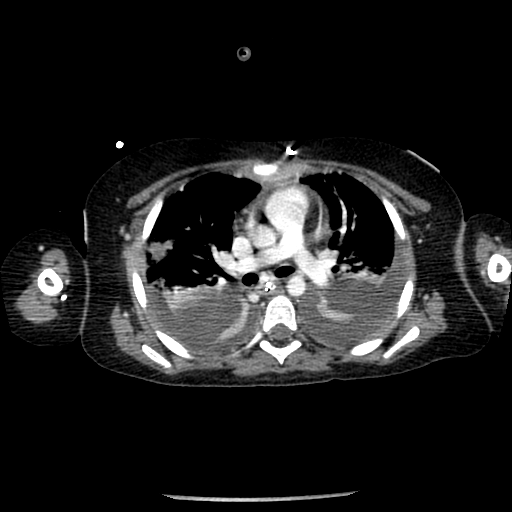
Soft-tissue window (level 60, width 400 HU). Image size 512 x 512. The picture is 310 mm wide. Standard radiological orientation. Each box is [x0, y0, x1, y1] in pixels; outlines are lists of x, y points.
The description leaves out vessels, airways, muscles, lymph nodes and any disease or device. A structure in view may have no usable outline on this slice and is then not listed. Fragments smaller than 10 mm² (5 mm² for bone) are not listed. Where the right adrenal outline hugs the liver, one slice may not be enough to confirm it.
Axial CT, female aged 8, IV contrast given.
Structures:
Spinal canal: [270, 323, 289, 341]
Right lung: outline 211,173 249,180 258,187 254,196 233,212 229,248 219,249 212,242 208,244 218,271 195,284 169,284 163,276 152,277 151,267 173,249 175,242 171,237 160,239 151,235 164,205 173,195 183,192 190,182
Left lung: outline 315,174 345,174 376,196 393,229 393,254 389,264 377,271 360,262 348,262 349,258 340,249 347,228 345,220 335,229 332,227 327,204 306,182 308,177; [330, 232, 339, 246]
Esophagus: [258, 280, 277, 295]
Skeleton: [37, 268, 62, 295]; outline 134,272 139,276 144,288 146,299 145,307 142,307 137,300 133,289 132,274; outline 159,200 161,202 159,212 155,218 148,235 143,239 142,233 145,221 152,208; [142, 345, 170, 367]; outline 157,331 164,333 179,343 186,350 189,357 183,357 178,355 168,348 158,337 156,333; [249, 332, 260, 346]; [254, 165, 276, 176]; outline 263,340 267,341 275,348 282,348 288,346 295,340 297,340 300,343 300,345 290,352 280,363 273,355 264,350 260,346 260,343; [263, 296, 296, 331]; outline 375,339 380,339 381,341 371,351 362,355 355,355 352,353 352,350 356,346; outline 385,199 392,205 400,219 405,234 403,238 398,234 394,227 383,201; outline 414,326 417,327 419,330 418,335 414,339 400,346 389,356 384,357 384,354; outline 409,280 412,284 412,294 406,309 400,316 398,316 398,303 404,286; [487, 254, 510, 281]
Outer skin contour: outline 333,136 370,138 417,154 437,169 468,212 491,214 510,225 510,299 498,329 479,350 382,377 278,387 185,387 124,375 100,365 75,343 36,345 22,339 13,330 1,298 1,260 22,238 36,230 56,229 77,239 82,233 83,210 90,190 126,154 163,140 186,137 291,141